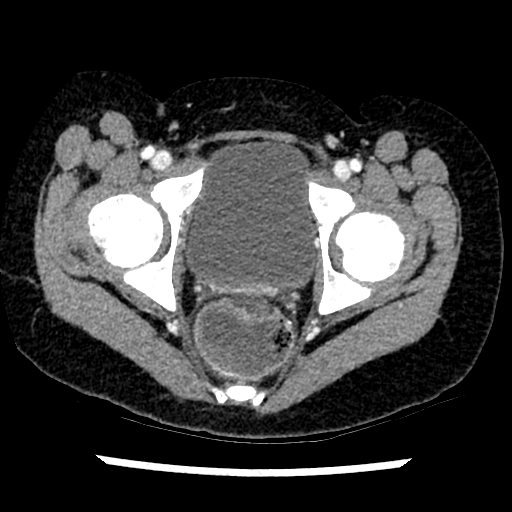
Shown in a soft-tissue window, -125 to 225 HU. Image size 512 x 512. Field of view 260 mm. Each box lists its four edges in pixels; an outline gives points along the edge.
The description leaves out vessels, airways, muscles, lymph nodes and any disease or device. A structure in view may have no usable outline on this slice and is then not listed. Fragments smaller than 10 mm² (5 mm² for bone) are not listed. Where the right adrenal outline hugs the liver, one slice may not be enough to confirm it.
Pediatric CT, axial slice, female, 10 years old, contrast-enhanced.
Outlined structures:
| Label | Position |
|---|---|
| Right femoral head | outline (117, 194) (130, 194) (145, 199) (157, 210) (163, 223) (157, 251) (146, 262) (134, 267) (119, 267) (106, 261) (88, 230) (87, 217) (91, 207) |
| Urinary bladder | outline (260, 142) (292, 146) (302, 154) (307, 164) (306, 200) (314, 247) (311, 273) (305, 282) (287, 287) (206, 283) (193, 273) (187, 260) (190, 230) (205, 173) (214, 155) (223, 148) |
| Rectum | outline (220, 298) (228, 298) (240, 308) (262, 317) (273, 312) (284, 317) (291, 328) (293, 341) (289, 355) (275, 371) (260, 378) (236, 378) (218, 373) (204, 361) (194, 342) (194, 320) (203, 306) |
| Uterus and cervix | left=213, top=285, right=278, bottom=296 |
| Left femoral head | outline (365, 211) (380, 211) (389, 215) (401, 226) (404, 233) (404, 253) (399, 268) (392, 276) (379, 282) (360, 281) (350, 276) (342, 266) (335, 241) (336, 232) (344, 220) (352, 214) |
| Other bones | outline (199, 169) (202, 169) (203, 172) (199, 193) (179, 216) (181, 221) (171, 274) (175, 309) (171, 310) (127, 283) (123, 277) (132, 269) (150, 262) (159, 262) (170, 249) (171, 226) (168, 214) (161, 204) (152, 198) (151, 192) (154, 186) (168, 178) (189, 175); outline (232, 386) (252, 387) (255, 390) (256, 395) (262, 393) (263, 397) (257, 405) (254, 405) (251, 398) (245, 400) (236, 400) (229, 396) (223, 402) (219, 402) (216, 397) (214, 389) (221, 391) (225, 394) (226, 391); outline (311, 182) (328, 188) (340, 189) (351, 197) (354, 207) (345, 215) (340, 216) (333, 224) (328, 238) (327, 254) (334, 271) (346, 275) (370, 291) (366, 298) (326, 314) (319, 311) (324, 284) (318, 229) (322, 224) (318, 221) (309, 202) (309, 184) |
| Skin surface | outline (91, 70) (127, 74) (157, 95) (169, 94) (188, 84) (211, 78) (273, 78) (306, 86) (347, 109) (353, 109) (374, 96) (396, 94) (426, 100) (459, 118) (478, 138) (495, 170) (504, 240) (503, 269) (493, 321) (470, 371) (439, 397) (383, 419) (342, 431) (284, 439) (231, 439) (163, 425) (78, 393) (43, 373) (18, 346) (1, 300) (1, 211) (22, 153) (42, 116) (70, 81) |